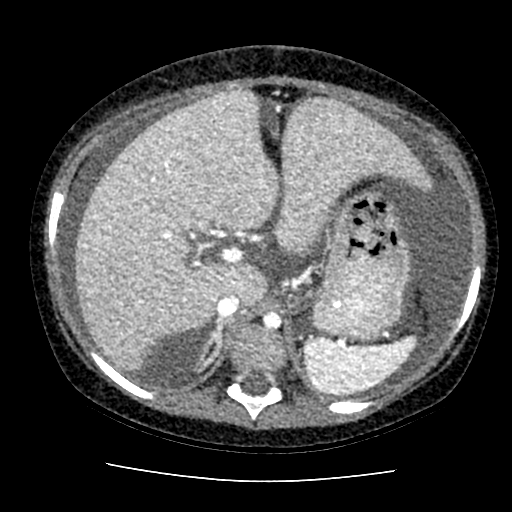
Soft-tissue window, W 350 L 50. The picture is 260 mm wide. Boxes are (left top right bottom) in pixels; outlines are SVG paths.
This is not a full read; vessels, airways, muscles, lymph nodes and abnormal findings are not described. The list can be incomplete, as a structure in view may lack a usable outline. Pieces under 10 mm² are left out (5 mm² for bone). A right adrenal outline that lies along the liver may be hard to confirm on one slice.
Axial CT image, boy, 4 years old, IV contrast given.
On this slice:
Liver at outline M231 89H248L257 97L261 144L278 176L277 202L270 218L254 229L213 227L190 230L187 234L191 249L190 266L248 262L267 278L268 293L262 300L248 306H243L235 295H221L213 316L204 325L188 333L173 334L159 340L151 347L145 364L138 370L120 369L95 345L78 306L74 250L82 216L101 176L132 139L167 114Z; outline M314 94L343 101L396 135L425 168L432 182V191L426 193L382 175L359 177L338 201L315 244L298 256L284 249L274 234L283 196L281 138L292 108L301 99Z. Right adrenal gland: outline M217 318L221 320L223 323L221 350L214 361L205 370L200 373H195L193 371L195 363L210 333L216 326Z. Spinal canal: (245 372 265 393). Spleen at outline M311 334L329 338L340 347L387 344L409 334H415L417 342L405 362L379 383L350 395H330L315 390L306 375L303 344Z. Stomach: outline M366 188L379 189L391 200L412 262L403 316L390 333L374 341L327 335L311 325L344 204L351 195Z. The skeleton is at outline M56 192L63 196V201L60 207L53 241L50 242L49 219L52 207V200Z; outline M93 353L101 358L128 381L150 393L152 396L150 398L140 397L122 387L106 374L97 364L92 355Z; outline M233 384H237L243 393L252 397H263L274 387L279 390L281 397L277 401L264 406L256 416L252 418L246 407L228 394L227 390Z; (330 401 368 413); outline M477 267L479 268L480 277L475 301L466 319L460 326H458L463 313L471 280L474 271Z. Outer skin contour at outline M249 45L298 46L336 54L410 88L441 111L466 139L481 165L493 201L498 242L495 288L483 332L459 382L443 400L428 409L382 429L343 441L286 449L232 447L176 437L119 417L87 399L68 380L46 336L34 294L29 256L34 197L44 167L67 130L101 99L143 74L198 54Z.